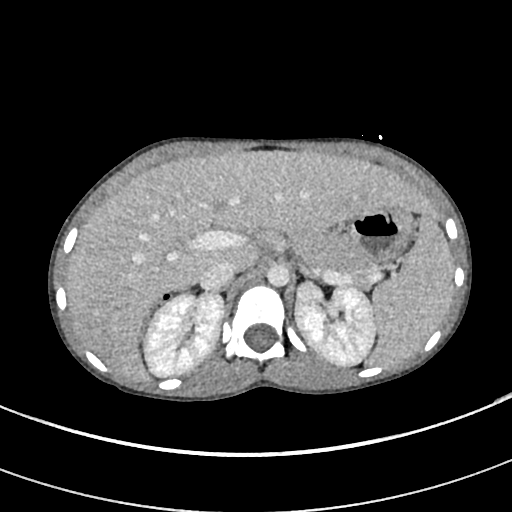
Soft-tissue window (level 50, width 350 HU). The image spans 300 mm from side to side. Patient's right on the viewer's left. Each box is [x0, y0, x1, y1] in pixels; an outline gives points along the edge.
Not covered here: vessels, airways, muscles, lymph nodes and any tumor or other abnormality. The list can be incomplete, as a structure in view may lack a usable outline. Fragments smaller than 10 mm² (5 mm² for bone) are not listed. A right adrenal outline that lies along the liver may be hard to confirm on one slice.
Axial CT, male, 7 years old, contrast given.
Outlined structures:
Liver at outline 254,151 331,154 370,162 417,189 431,202 441,219 400,207 379,206 364,209 330,227 294,231 277,243 255,239 260,252 251,266 236,271 231,263 214,263 194,284 165,293 150,307 139,328 137,347 141,363 153,381 141,381 119,373 85,346 70,313 67,272 72,250 84,224 112,194 148,170 188,158; area 124.0 cm². The large bowel is at outline 170,292 172,294 171,297 166,300 155,311 144,330 141,346 142,352 140,353 139,335 142,325 149,311 155,303; area 1.2 cm². Right kidney at outline 203,293 218,294 224,303 221,330 215,346 198,365 185,373 171,377 154,375 148,368 144,354 144,336 151,320 172,298 182,294 198,297; area 17.8 cm². Right adrenal: [213, 287, 226, 291]. Vertebral canal at [245, 325, 274, 350]. Pancreas: outline 301,231 347,234 356,247 377,264 370,272 371,285 369,289 363,290 350,285 352,277 347,272 311,265 305,261 294,249 290,240 294,233; area 9.6 cm². Left kidney: outline 307,281 314,283 321,290 323,299 319,305 330,322 345,320 344,314 331,301 337,287 354,287 368,299 373,312 375,333 368,353 358,363 347,366 333,363 315,351 301,334 294,318 294,310 298,286; area 16.7 cm². The left adrenal is at outline 304,269 320,279 324,283 324,285 314,278 305,277 303,275. Stomach: outline 383,208 404,210 411,214 413,222 409,239 403,251 391,259 378,261 368,256 356,244 350,233 350,225 357,215; area 9.0 cm². Spleen at outline 423,217 436,223 449,247 453,289 448,310 414,353 393,363 367,366 364,364 378,342 372,293 378,285 398,274 405,256 416,242; area 26.2 cm². Bone at [56, 288, 66, 309]; [64, 228, 77, 252]; [86, 352, 106, 371]; [159, 379, 180, 389]; outline 257,286 269,288 278,295 284,316 281,333 279,334 273,326 261,321 249,325 243,333 243,339 248,347 259,354 267,351 277,342 283,347 284,353 279,357 261,360 256,357 239,356 235,352 227,355 226,347 229,341 223,340 223,325 226,322 232,328 240,298 245,292; [288, 328, 305, 351]; [359, 367, 381, 376]; [425, 331, 440, 350]; [446, 219, 457, 238]; [455, 268, 463, 285]. Body surface (skin) at outline 181,136 342,136 384,144 416,161 454,201 469,239 469,298 452,336 438,352 413,371 390,381 339,393 308,394 260,387 217,401 163,401 131,395 97,378 68,350 52,317 48,268 54,243 77,203 112,168 149,144.